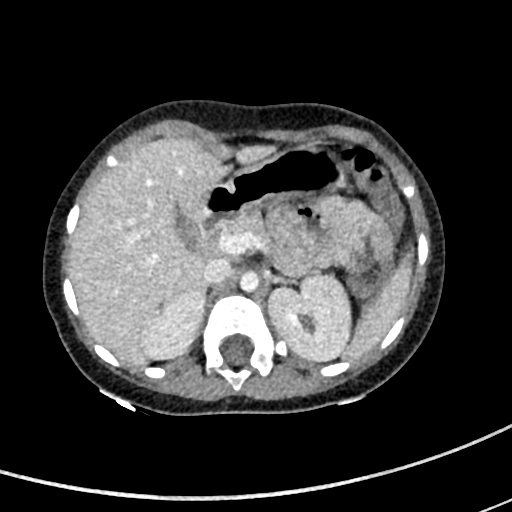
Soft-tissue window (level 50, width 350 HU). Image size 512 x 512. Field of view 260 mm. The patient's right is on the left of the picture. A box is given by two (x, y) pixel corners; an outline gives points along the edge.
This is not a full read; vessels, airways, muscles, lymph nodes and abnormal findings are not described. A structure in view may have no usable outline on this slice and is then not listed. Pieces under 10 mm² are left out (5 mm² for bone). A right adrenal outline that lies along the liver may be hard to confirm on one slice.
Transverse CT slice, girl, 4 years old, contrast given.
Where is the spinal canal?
At (220, 335)-(251, 365).
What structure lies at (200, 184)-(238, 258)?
Duodenum.
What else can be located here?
Liver: outline (171, 138) (192, 140) (222, 166) (232, 167) (205, 192) (198, 222) (181, 209) (174, 214) (175, 235) (187, 252) (196, 254) (204, 262) (202, 275) (207, 285) (202, 289) (176, 293) (159, 313) (143, 324) (138, 333) (138, 344) (148, 363) (141, 370) (133, 370) (122, 365) (98, 343) (84, 324) (68, 271) (70, 241) (84, 202) (99, 180) (134, 150); (236, 146)-(275, 164); about 56.5 cm² on this slice
Right kidney: outline (191, 291) (197, 291) (204, 296) (204, 320) (193, 343) (186, 352) (176, 357) (165, 359) (147, 357) (140, 344) (143, 327) (159, 315) (171, 299); about 7.9 cm² on this slice
Gallbladder: (175, 211)-(200, 252); about 2.0 cm² on this slice
Pancreas: (220, 252)-(240, 262); outline (251, 210) (257, 210) (261, 213) (263, 226) (269, 236) (269, 244) (266, 244) (261, 241) (248, 229) (234, 235) (226, 235) (223, 232) (224, 228) (228, 224) (239, 219) (240, 214) (242, 212); about 2.5 cm² on this slice
Stomach: outline (295, 146) (321, 148) (338, 160) (340, 178) (334, 187) (307, 197) (267, 203) (255, 209) (240, 211) (234, 188) (227, 181) (229, 177) (242, 167); about 12.6 cm² on this slice
Small intestine: outline (328, 194) (360, 200) (378, 215) (389, 229) (392, 258) (389, 261) (379, 259) (372, 238) (365, 235) (361, 241) (365, 254) (358, 258) (358, 265) (352, 271) (331, 265) (324, 270) (313, 269) (296, 279) (275, 268) (269, 258) (271, 237) (265, 224) (268, 208); about 20.3 cm² on this slice
Left kidney: outline (316, 275) (329, 276) (339, 281) (350, 305) (347, 343) (338, 356) (328, 361) (313, 361) (292, 352) (276, 333) (268, 312) (268, 297) (274, 290) (288, 287) (298, 292) (303, 280); about 14.4 cm² on this slice
Large intestine: outline (344, 147) (371, 150) (377, 160) (388, 170) (393, 185) (406, 209) (405, 221) (396, 245) (393, 244) (393, 234) (385, 218) (373, 208) (363, 193) (352, 188) (346, 181) (345, 171) (339, 156) (341, 149); outline (367, 237) (371, 240) (373, 246) (373, 256) (381, 262) (393, 261) (394, 269) (375, 298) (366, 307) (361, 309) (348, 287) (346, 277) (358, 269) (360, 259) (367, 255) (363, 242); about 12.0 cm² on this slice
Spleen: outline (409, 246) (413, 251) (413, 267) (408, 298) (402, 313) (381, 343) (370, 354) (359, 359) (342, 360) (341, 357) (356, 332) (362, 314) (377, 299); about 7.8 cm² on this slice
Skeleton: (64, 280)-(78, 313); (67, 206)-(79, 232); (95, 345)-(118, 365); (108, 156)-(116, 165); (145, 368)-(164, 378); outline (230, 296) (241, 296) (255, 303) (260, 309) (273, 347) (275, 348) (281, 341) (285, 345) (284, 355) (277, 352) (275, 348) (273, 349) (270, 358) (271, 367) (265, 375) (262, 375) (250, 362) (254, 352) (253, 340) (248, 335) (239, 332) (226, 335) (220, 340) (218, 351) (222, 363) (217, 367) (207, 367) (204, 332) (216, 303); (219, 369)-(249, 389); (321, 362)-(348, 375); (382, 319)-(403, 347); (404, 186)-(413, 196); (418, 235)-(427, 263)
Outer skin contour: outline (190, 99) (246, 104) (313, 102) (350, 110) (384, 128) (408, 153) (427, 180) (437, 203) (445, 243) (439, 304) (425, 337) (412, 356) (367, 396) (346, 404) (295, 413) (169, 415) (133, 409) (114, 401) (84, 376) (67, 353) (48, 311) (42, 283) (45, 237) (54, 206) (80, 163) (117, 125) (156, 104)